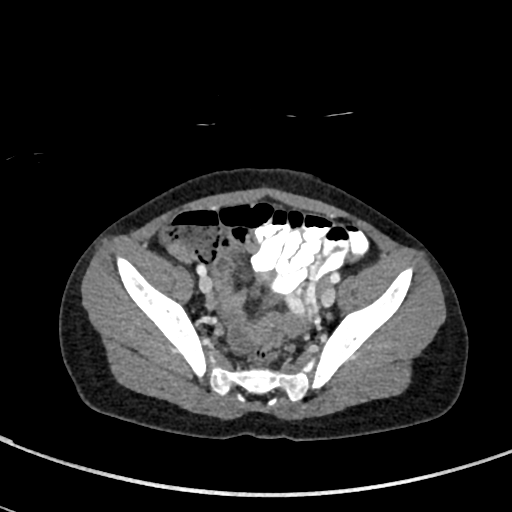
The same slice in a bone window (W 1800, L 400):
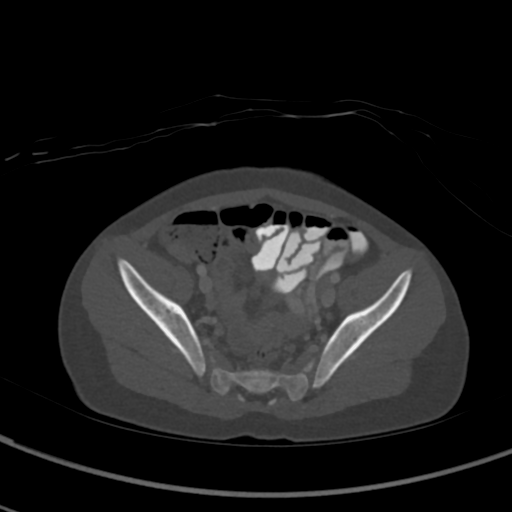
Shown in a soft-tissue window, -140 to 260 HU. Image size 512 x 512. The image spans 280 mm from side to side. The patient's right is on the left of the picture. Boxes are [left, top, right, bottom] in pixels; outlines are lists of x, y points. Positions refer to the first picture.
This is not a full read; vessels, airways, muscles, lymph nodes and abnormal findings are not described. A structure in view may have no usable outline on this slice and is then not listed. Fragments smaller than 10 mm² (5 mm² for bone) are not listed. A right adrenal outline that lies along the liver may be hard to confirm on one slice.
Axial CT image, boy, 6 years old, contrast given.
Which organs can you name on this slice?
Small intestine and large intestine.
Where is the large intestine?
Outline 196,208 213,209 218,214 221,244 217,259 212,265 192,260 181,243 172,242 161,245 157,240 160,228 168,219 181,210; outline 274,330 279,330 284,335 284,344 279,355 271,363 264,366 256,366 251,364 248,361 249,355 256,348 263,345 268,339 271,332.
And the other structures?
- Small intestine: outline 249,201 281,204 354,224 365,235 369,248 360,260 331,270 318,280 318,312 307,331 294,336 274,328 263,343 238,356 226,339 212,273 223,244 219,207
- Bones: outline 119,258 129,262 153,288 181,306 201,345 205,362 205,371 202,375 200,376 194,371 184,356 128,293 119,273; outline 215,368 228,372 236,370 243,372 251,370 269,370 278,374 292,376 303,373 307,378 307,387 301,397 295,400 290,398 286,388 281,385 277,385 263,392 258,392 250,391 235,381 228,387 227,391 222,394 215,390 212,385 212,371; outline 407,269 411,269 410,283 397,309 359,346 352,356 337,368 328,380 319,387 313,387 312,384 324,346 343,319 348,314 372,304
- Skin surface: outline 243,167 285,168 327,180 397,223 434,256 455,291 468,336 463,385 446,412 418,425 345,439 204,439 114,419 93,410 81,399 62,359 58,318 67,280 83,252 109,225 165,190 203,174